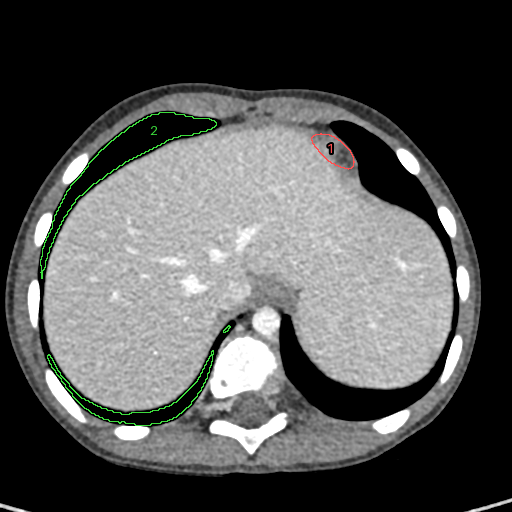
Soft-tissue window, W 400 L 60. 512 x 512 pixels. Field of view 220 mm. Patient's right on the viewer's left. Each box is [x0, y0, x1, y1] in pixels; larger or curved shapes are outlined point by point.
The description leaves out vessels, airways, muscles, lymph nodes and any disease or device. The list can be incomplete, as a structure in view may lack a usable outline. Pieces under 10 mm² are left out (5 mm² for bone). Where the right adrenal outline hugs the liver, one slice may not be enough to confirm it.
Axial CT, male aged 6, contrast given.
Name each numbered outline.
1: heart
2: right lung
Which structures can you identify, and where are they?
Right lung: outline 159,112 209,118 214,120 216,125 206,131 169,139 126,161 80,195 55,234 41,278 42,248 52,227 54,215 70,185 111,140 139,120; outline 212,350 212,361 207,378 191,404 176,417 150,425 135,425 123,421 120,423 117,421 109,421 91,413 72,396 51,367 47,358 49,354 60,374 82,398 102,408 128,414 131,412 157,410 175,402 197,380
Liver: outline 265,125 285,126 299,132 336,170 351,191 366,200 402,210 432,231 445,256 451,284 449,327 435,360 431,362 434,331 428,303 417,285 394,265 383,267 360,283 333,287 299,288 281,275 246,273 244,279 228,285 219,293 215,324 203,359 191,380 177,395 156,405 135,409 113,408 93,400 73,383 59,364 46,328 48,264 70,214 103,182 154,152 184,142
Spinal canal: [232, 394, 268, 424]
Esophagus: [257, 281, 283, 301]
Left lung: outline 285,317 289,319 295,341 309,363 322,376 344,388 373,392 404,390 421,382 442,357 442,367 437,378 421,396 396,411 369,419 336,417 315,405 288,376 280,343 280,332; outline 335,122 348,122 362,128 379,139 395,155 398,162 421,185 431,201 437,219 446,234 449,252 428,220 415,211 371,191 362,182 356,154 334,130 332,125
Spleen: outline 389,267 396,268 408,278 427,306 432,344 425,370 411,383 394,387 360,386 331,377 313,361 302,342 296,321 298,298 308,290 362,284
Heart: outline 320,133 334,136 350,150 354,161 353,166 351,168 344,168 331,163 318,151 312,143 311,137 315,134
Bones: [27, 280, 39, 327]; [34, 213, 51, 246]; outline 48,370 53,373 63,388 78,406 85,421 82,422 75,418 51,392 46,381 46,371; [62, 154, 87, 183]; [114, 426, 149, 440]; outline 245,336 265,344 275,358 276,367 272,373 266,376 258,389 244,390 225,397 216,397 210,388 210,380 213,377 214,367 220,352 231,341; outline 280,413 284,413 286,415 284,418 286,422 285,425 280,430 266,437 252,453 250,453 235,438 213,433 210,430 211,424 216,420 226,421 247,430 258,429; [373, 410, 409, 434]; [397, 148, 419, 174]; [438, 206, 456, 237]; [441, 335, 462, 383]; [456, 266, 469, 300]
Skin surface: outline 179,83 260,90 320,90 359,102 388,119 419,149 457,205 473,244 480,279 479,315 471,354 459,383 437,415 407,439 372,460 338,471 259,477 179,475 125,467 105,461 81,445 54,419 30,386 0,311 1,284 24,217 61,157 100,116 136,94